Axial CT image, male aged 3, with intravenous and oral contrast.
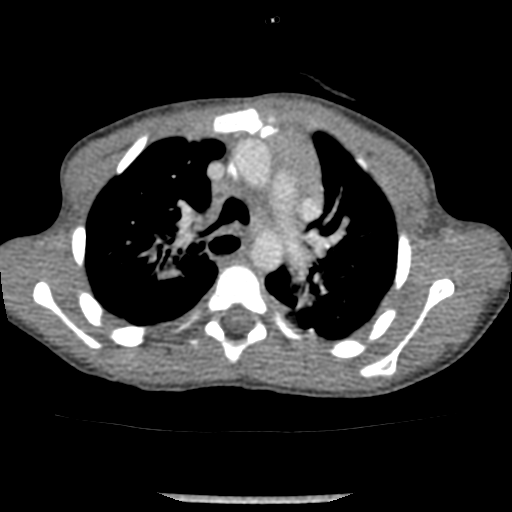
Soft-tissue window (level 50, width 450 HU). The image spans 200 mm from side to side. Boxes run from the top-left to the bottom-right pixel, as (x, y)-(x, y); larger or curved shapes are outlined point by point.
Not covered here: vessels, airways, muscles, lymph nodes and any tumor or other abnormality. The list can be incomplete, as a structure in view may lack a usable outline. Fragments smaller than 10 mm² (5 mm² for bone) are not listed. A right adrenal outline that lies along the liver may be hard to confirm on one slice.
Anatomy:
Spinal canal: outline (232, 306) (241, 306) (245, 308) (250, 314) (252, 324) (251, 327) (244, 333) (231, 332) (224, 324) (224, 313) (228, 308)
Right lung: outline (168, 138) (182, 138) (189, 144) (215, 140) (222, 144) (223, 151) (205, 168) (209, 181) (206, 207) (196, 209) (179, 198) (175, 203) (178, 217) (169, 231) (156, 233) (149, 247) (140, 255) (153, 265) (151, 273) (159, 281) (183, 275) (179, 263) (190, 255) (188, 250) (192, 246) (197, 249) (195, 254) (205, 256) (217, 272) (207, 290) (181, 314) (154, 323) (136, 324) (107, 309) (96, 297) (86, 268) (86, 224) (94, 202) (107, 184) (121, 175) (149, 146)
Left lung: (267, 268)-(294, 304); outline (316, 134) (323, 134) (334, 141) (378, 189) (391, 211) (395, 226) (395, 266) (391, 282) (372, 313) (339, 337) (327, 337) (313, 325) (304, 326) (299, 319) (300, 313) (311, 310) (331, 293) (326, 286) (330, 276) (326, 261) (329, 252) (333, 253) (348, 235) (352, 221) (345, 212) (333, 231) (324, 231) (338, 210) (344, 187) (339, 186) (330, 209) (326, 211) (326, 188) (315, 143)
Thymus: outline (285, 129) (295, 129) (309, 135) (319, 169) (322, 188) (321, 197) (307, 191) (269, 147) (266, 137)
Esophagus: outline (223, 228) (229, 228) (240, 232) (244, 235) (245, 242) (242, 251) (237, 256) (228, 260) (219, 261) (209, 256) (206, 251) (205, 244) (207, 238) (212, 233)
Bones: outline (41, 281) (46, 283) (48, 286) (52, 299) (60, 311) (78, 329) (97, 342) (100, 345) (99, 347) (94, 348) (89, 346) (56, 313) (48, 307) (43, 306) (34, 300) (34, 288) (36, 284); (72, 227)-(85, 264); (79, 293)-(101, 325); (111, 326)-(143, 346); outline (144, 136) (146, 137) (146, 142) (142, 149) (120, 172) (118, 172) (117, 167) (120, 161) (130, 148) (140, 138); outline (211, 321) (217, 322) (223, 332) (225, 341) (234, 346) (238, 346) (245, 343) (247, 341) (248, 334) (258, 323) (260, 323) (265, 328) (266, 334) (264, 338) (247, 344) (243, 348) (238, 357) (234, 361) (232, 361) (225, 354) (222, 343) (218, 339) (209, 335) (206, 332) (205, 327); outline (232, 266) (243, 266) (255, 276) (259, 284) (261, 298) (265, 304) (266, 309) (264, 312) (254, 312) (240, 302) (234, 302) (225, 309) (210, 309) (208, 304) (216, 291) (220, 275) (227, 268); outline (251, 108) (255, 110) (261, 122) (261, 124) (255, 132) (250, 133) (245, 130) (221, 132) (214, 130) (214, 120) (216, 117); outline (277, 315) (289, 329) (299, 336) (298, 338) (289, 337) (282, 331) (276, 322); (331, 340)-(364, 357); outline (444, 278) (450, 280) (453, 284) (453, 293) (440, 300) (426, 312) (421, 323) (398, 353) (395, 362) (395, 370) (389, 375) (363, 375) (360, 372) (363, 368) (389, 355) (404, 340) (415, 325) (424, 309) (429, 295) (429, 289) (436, 280); (370, 310)-(395, 339); (396, 235)-(410, 288)
Skin surface: outline (277, 92) (324, 96) (352, 107) (392, 130) (423, 158) (441, 201) (452, 213) (484, 224) (510, 239) (511, 272) (507, 297) (510, 302) (460, 358) (411, 385) (363, 398) (319, 398) (226, 387) (150, 391) (102, 379) (73, 367) (21, 330) (1, 308) (1, 303) (4, 303) (0, 282) (1, 241) (35, 232) (54, 217) (59, 205) (64, 160) (81, 139) (116, 120) (161, 104)